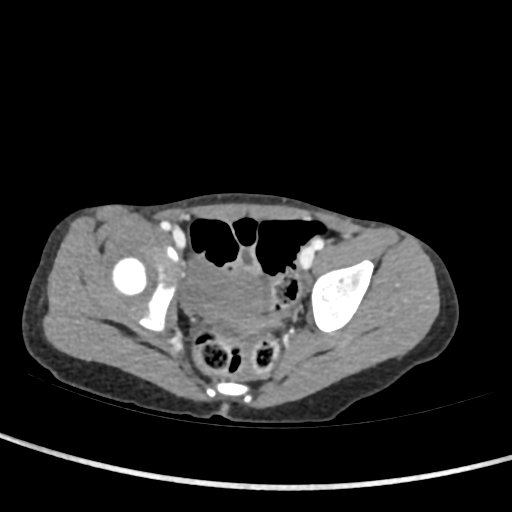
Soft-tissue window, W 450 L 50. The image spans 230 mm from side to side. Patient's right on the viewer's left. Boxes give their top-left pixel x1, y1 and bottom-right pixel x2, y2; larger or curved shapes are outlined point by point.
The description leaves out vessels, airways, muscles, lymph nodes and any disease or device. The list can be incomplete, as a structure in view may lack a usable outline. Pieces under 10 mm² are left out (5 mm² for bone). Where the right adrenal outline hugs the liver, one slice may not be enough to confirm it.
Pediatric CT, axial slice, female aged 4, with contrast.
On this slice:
The right femoral head is at x1=113 y1=258 x2=146 y2=294. Urinary bladder at outline [193, 257, 200, 258, 225, 274, 233, 274, 244, 269, 261, 276, 267, 284, 269, 293, 267, 308, 256, 314, 236, 313, 211, 317, 198, 317, 186, 313, 181, 305, 180, 286, 187, 274, 187, 262]. Small intestine at outline [199, 215, 221, 219, 240, 216, 255, 217, 257, 219, 256, 238, 250, 246, 250, 251, 258, 272, 242, 267, 233, 272, 223, 271, 197, 255, 190, 246, 187, 225, 189, 220]. Rectum: outline [203, 329, 216, 330, 225, 337, 234, 339, 259, 333, 273, 335, 280, 346, 280, 356, 275, 371, 265, 379, 251, 381, 227, 381, 208, 377, 195, 366, 190, 344, 191, 336]. Uterus and cervix at x1=228 y1=316 x2=277 y2=334. The large intestine is at outline [283, 218, 317, 218, 324, 222, 328, 229, 325, 234, 309, 240, 301, 249, 297, 259, 302, 288, 301, 298, 286, 317, 277, 318, 270, 312, 270, 284, 258, 268, 252, 249, 258, 240, 260, 221]. Other bones at outline [160, 283, 163, 284, 164, 288, 172, 287, 174, 291, 165, 312, 163, 328, 160, 330, 153, 330, 145, 327, 139, 322, 141, 319, 148, 315, 148, 304]; x1=167 y1=247 x2=177 y2=261; x1=217 y1=383 x2=247 y2=395; outline [364, 260, 371, 262, 373, 268, 369, 283, 357, 309, 340, 328, 331, 332, 321, 330, 317, 326, 313, 315, 312, 290, 315, 283, 328, 272, 353, 266]. The skin surface is at outline [226, 193, 280, 196, 322, 210, 389, 224, 418, 238, 440, 258, 455, 291, 457, 322, 447, 345, 432, 359, 381, 391, 331, 419, 311, 423, 243, 423, 153, 411, 72, 387, 51, 375, 32, 357, 22, 330, 24, 303, 45, 243, 62, 219, 93, 205, 159, 204].